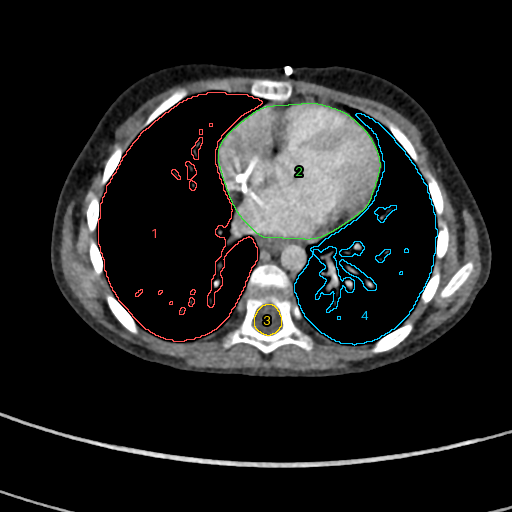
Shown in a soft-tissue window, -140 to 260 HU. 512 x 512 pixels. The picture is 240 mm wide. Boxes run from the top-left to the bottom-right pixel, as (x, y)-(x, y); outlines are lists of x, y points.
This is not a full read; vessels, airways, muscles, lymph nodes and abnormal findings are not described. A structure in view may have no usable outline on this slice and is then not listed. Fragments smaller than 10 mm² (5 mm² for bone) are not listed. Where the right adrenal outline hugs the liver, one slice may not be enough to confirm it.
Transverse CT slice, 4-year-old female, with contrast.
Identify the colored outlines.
1: right lung
2: heart
3: spinal canal
4: left lung
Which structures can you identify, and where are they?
- Right lung: outline (207, 92) (247, 94) (262, 101) (242, 115) (217, 142) (215, 163) (232, 211) (227, 225) (219, 225) (215, 230) (218, 236) (224, 237) (225, 246) (215, 262) (207, 304) (213, 305) (214, 292) (222, 284) (220, 271) (224, 266) (224, 256) (238, 241) (251, 237) (257, 247) (257, 260) (235, 306) (216, 329) (194, 339) (173, 341) (145, 329) (112, 290) (98, 244) (100, 203) (106, 185) (140, 133) (179, 102) with a hole (200, 137) (202, 142) (195, 159) (191, 149) with a hole (187, 161) (196, 171) (190, 179) (187, 178); 58.3 cm²
- Heart: outline (301, 103) (317, 103) (340, 110) (367, 132) (379, 156) (377, 180) (366, 207) (333, 231) (310, 239) (263, 237) (241, 218) (232, 204) (220, 170) (218, 149) (226, 135) (256, 110); 38.4 cm²
- Spinal canal: (254, 304)-(281, 335)
- Esophagus: (261, 239)-(283, 253)
- Left lung: outline (356, 113) (378, 122) (415, 165) (427, 185) (437, 236) (431, 272) (409, 314) (379, 338) (354, 345) (331, 339) (304, 316) (294, 292) (294, 283) (312, 255) (310, 248) (355, 220) (372, 202) (378, 189) (384, 170) (378, 140) with a hole (391, 205) (396, 208) (381, 222) (374, 212) (379, 207) (385, 209) with a hole (355, 241) (364, 247) (359, 255) (342, 256) (339, 253) with a hole (329, 246) (336, 249) (333, 257) (340, 279) (349, 277) (354, 281) (354, 288) (348, 292) (343, 285) (336, 307) (327, 312) (334, 293) (321, 292) (315, 298) (326, 279) (319, 274) (325, 265) (313, 250) (321, 252) with a hole (342, 259) (369, 277) (376, 288) (368, 290) (358, 277) (342, 267) (339, 263); 34.5 cm²
- Bones: (87, 199)-(98, 230); (90, 243)-(102, 273); (103, 150)-(120, 182); (108, 297)-(135, 331); outline (182, 92) (183, 95) (176, 102) (162, 111) (149, 122) (147, 122) (150, 116) (165, 101) (174, 94); outline (273, 299) (278, 302) (287, 302) (289, 304) (289, 317) (293, 326) (309, 337) (313, 343) (309, 349) (295, 343) (285, 343) (268, 352) (261, 350) (251, 343) (243, 341) (236, 342) (228, 347) (224, 345) (226, 340) (231, 337) (232, 333) (243, 324) (248, 311) (247, 304) (249, 300) (261, 302) (254, 312) (251, 326) (258, 333) (265, 336) (271, 336) (280, 331) (283, 327) (283, 322) (280, 309); (251, 266)-(286, 287); (252, 80)-(291, 99); outline (407, 325) (411, 327) (409, 332) (396, 345) (383, 351) (374, 350) (378, 343) (384, 337); outline (391, 126) (397, 129) (409, 141) (415, 152) (415, 159) (396, 138) (391, 130); (422, 274)-(439, 301); (429, 179)-(443, 213); (437, 227)-(448, 257); (441, 263)-(471, 296)
- Skin surface: outline (187, 63) (255, 68) (347, 67) (383, 78) (412, 97) (429, 116) (462, 174) (489, 237) (489, 272) (464, 316) (435, 341) (401, 360) (366, 371) (319, 377) (262, 377) (177, 369) (135, 356) (92, 329) (68, 303) (52, 269) (52, 228) (62, 187) (99, 121) (121, 93) (148, 74)